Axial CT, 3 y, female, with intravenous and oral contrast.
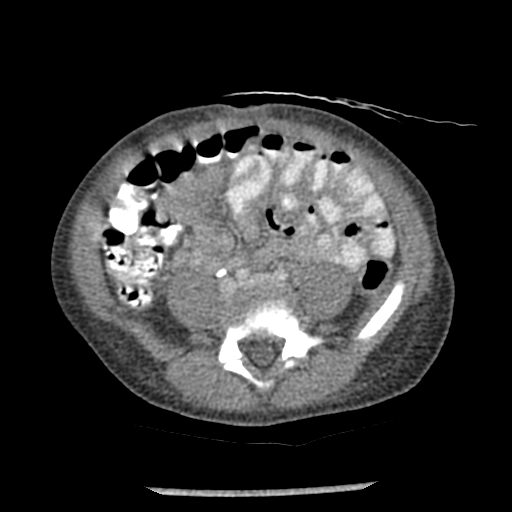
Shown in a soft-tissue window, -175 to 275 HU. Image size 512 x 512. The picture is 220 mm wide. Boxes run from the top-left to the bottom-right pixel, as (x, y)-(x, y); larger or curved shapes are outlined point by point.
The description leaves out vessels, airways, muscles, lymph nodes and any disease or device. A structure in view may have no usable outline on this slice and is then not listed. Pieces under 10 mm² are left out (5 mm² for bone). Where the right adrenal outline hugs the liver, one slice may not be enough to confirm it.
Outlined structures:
Small intestine: outline (248, 122) (295, 130) (348, 152) (367, 171) (386, 206) (395, 234) (393, 254) (367, 253) (352, 275) (333, 261) (293, 266) (266, 252) (237, 249) (214, 269) (189, 266) (169, 275) (169, 248) (163, 240) (150, 232) (123, 231) (99, 218) (105, 193) (148, 150) (196, 132)
Large intestine: outline (107, 225) (125, 235) (150, 235) (165, 244) (154, 302) (145, 311) (124, 309) (114, 296) (99, 241) (99, 233); (356, 255)-(392, 297)
Skeleton: outline (272, 304) (277, 307) (282, 304) (286, 310) (290, 311) (289, 314) (297, 320) (298, 327) (305, 334) (320, 341) (310, 346) (304, 356) (290, 356) (283, 360) (282, 350) (285, 344) (283, 337) (269, 333) (265, 328) (259, 328) (253, 329) (240, 338) (236, 343) (241, 353) (242, 365) (255, 380) (269, 384) (259, 386) (247, 377) (225, 369) (218, 357) (230, 327) (244, 324) (248, 315) (253, 315) (258, 309) (261, 310) (264, 305) (269, 308); (286, 361)-(292, 366); outline (398, 283) (402, 284) (403, 287) (401, 298) (396, 308) (382, 326) (373, 335) (366, 339) (359, 338) (358, 336) (360, 332) (381, 307)
Outer skin contour: outline (265, 101) (306, 104) (335, 111) (377, 138) (413, 172) (427, 191) (435, 210) (439, 235) (453, 277) (454, 301) (441, 349) (422, 378) (405, 392) (352, 411) (264, 427) (238, 427) (201, 421) (162, 409) (145, 401) (118, 380) (64, 315) (52, 284) (51, 254) (56, 229) (72, 194) (99, 158) (125, 135) (157, 116) (189, 106)